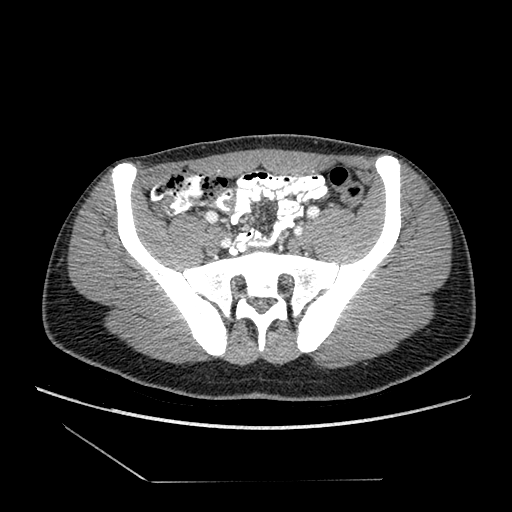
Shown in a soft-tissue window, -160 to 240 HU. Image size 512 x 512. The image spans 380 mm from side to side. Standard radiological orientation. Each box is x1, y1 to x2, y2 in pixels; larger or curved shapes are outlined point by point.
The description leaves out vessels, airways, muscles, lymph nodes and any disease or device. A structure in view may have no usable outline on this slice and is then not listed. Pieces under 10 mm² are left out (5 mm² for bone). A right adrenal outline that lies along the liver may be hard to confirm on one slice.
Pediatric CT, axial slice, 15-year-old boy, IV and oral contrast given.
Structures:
Large bowel: x1=150 y1=170 x2=231 y2=215; x1=327 y1=163 x2=364 y2=205. Small bowel at outline [251, 171, 279, 175, 321, 174, 328, 190, 324, 196, 304, 206, 303, 214, 278, 246, 246, 249, 233, 254, 229, 248, 237, 233, 244, 228, 265, 233, 275, 218, 278, 206, 276, 200, 266, 199, 262, 203, 261, 212, 251, 215, 238, 225, 232, 225, 212, 207, 211, 204, 238, 177]. The bone is at outline [382, 156, 395, 158, 400, 166, 400, 230, 397, 239, 342, 309, 330, 333, 312, 351, 304, 352, 298, 348, 298, 326, 306, 310, 325, 293, 326, 288, 320, 289, 294, 315, 292, 297, 295, 280, 291, 274, 281, 273, 277, 277, 276, 291, 286, 304, 286, 317, 270, 322, 261, 351, 257, 326, 249, 317, 236, 317, 237, 304, 243, 298, 258, 314, 264, 314, 278, 301, 276, 297, 250, 295, 246, 279, 240, 273, 229, 281, 231, 302, 227, 316, 214, 301, 199, 293, 215, 308, 226, 331, 225, 351, 212, 355, 197, 342, 174, 302, 124, 247, 118, 233, 112, 173, 119, 164, 128, 163, 136, 169, 130, 201, 137, 236, 150, 255, 167, 268, 182, 273, 255, 252, 299, 255, 336, 262, 338, 267, 353, 263, 370, 251, 382, 231, 385, 188, 375, 166]. Body surface (skin) at outline [259, 134, 302, 134, 383, 148, 403, 156, 432, 180, 457, 217, 473, 272, 475, 323, 471, 337, 460, 351, 421, 375, 364, 397, 337, 401, 218, 400, 186, 397, 133, 383, 84, 363, 51, 342, 42, 319, 46, 271, 58, 233, 90, 183, 108, 166, 125, 158, 198, 142].